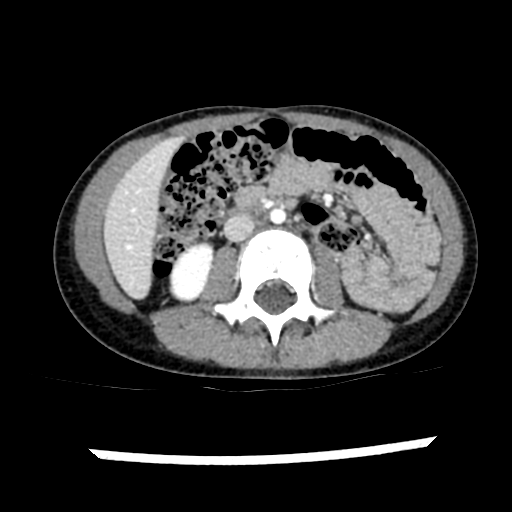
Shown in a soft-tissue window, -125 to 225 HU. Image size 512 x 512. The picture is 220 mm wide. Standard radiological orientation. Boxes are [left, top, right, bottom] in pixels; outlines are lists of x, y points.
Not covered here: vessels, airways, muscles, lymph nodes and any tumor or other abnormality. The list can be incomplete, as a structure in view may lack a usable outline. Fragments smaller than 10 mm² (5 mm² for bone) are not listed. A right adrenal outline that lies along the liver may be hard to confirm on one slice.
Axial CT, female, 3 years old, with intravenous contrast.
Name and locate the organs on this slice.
The liver is at outline 177,136 183,139 169,157 159,183 149,286 146,294 137,299 123,289 110,264 104,239 105,213 114,190 131,167 153,147; 11.7 cm². Duodenum: [228, 206, 267, 224]. Small intestine: outline 299,125 315,125 349,134 371,134 398,153 419,178 439,231 440,257 431,288 412,309 394,313 369,307 357,303 347,293 340,261 345,255 360,250 366,258 378,256 390,266 394,263 381,237 356,211 343,191 304,192 293,209 287,206 281,195 267,195 246,204 234,200 241,189 264,185 270,179 276,169 278,152 290,142 293,129; 32.2 cm². Large intestine: outline 264,117 282,118 290,127 287,142 274,153 271,175 265,181 239,188 223,207 216,229 201,242 185,249 167,276 155,276 152,259 158,208 175,152 199,132 246,125; outline 307,200 313,200 319,203 328,211 353,226 360,235 360,242 358,245 342,254 335,254 320,245 312,236 300,213 300,205; 23.3 cm². The right kidney is at [171, 244, 212, 300]; 3.2 cm². Bones: outline 269,231 285,232 305,244 312,265 308,285 309,299 317,308 331,312 320,319 313,314 305,320 291,317 282,324 275,344 267,326 259,318 250,316 241,322 236,318 230,323 215,309 217,305 232,303 239,296 242,289 238,274 240,258 253,238 with a hole 277,277 293,287 298,299 282,313 271,315 252,297 263,281. Skin surface at outline 306,105 344,108 389,124 427,148 454,178 473,219 477,266 469,297 452,325 427,348 397,364 354,375 312,380 239,380 179,375 132,361 89,334 62,297 54,270 53,250 63,204 91,161 126,132 171,114 213,106 280,110.